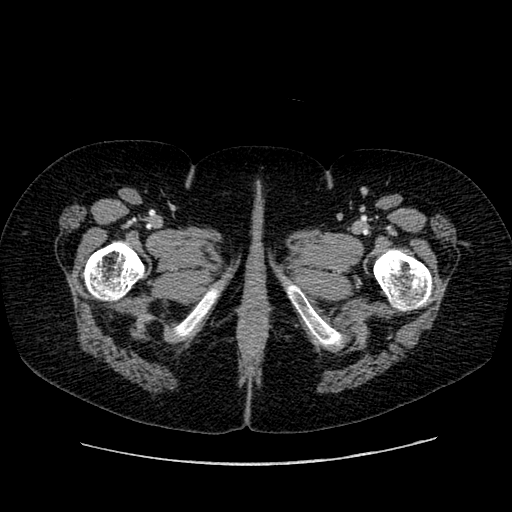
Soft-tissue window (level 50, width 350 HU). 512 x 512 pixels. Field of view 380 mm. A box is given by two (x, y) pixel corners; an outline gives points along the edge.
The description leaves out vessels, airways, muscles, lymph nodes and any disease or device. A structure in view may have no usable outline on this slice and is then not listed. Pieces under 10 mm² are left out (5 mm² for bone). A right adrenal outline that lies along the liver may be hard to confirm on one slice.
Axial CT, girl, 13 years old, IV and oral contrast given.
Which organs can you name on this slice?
Upper right femur and upper left femur.
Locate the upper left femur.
Outline (391, 250) (397, 250) (413, 258) (428, 270) (431, 276) (431, 289) (427, 301) (423, 305) (409, 310) (399, 310) (391, 305) (388, 296) (373, 271) (376, 261).
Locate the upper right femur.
Outline (115, 242) (130, 248) (137, 255) (144, 268) (141, 276) (122, 297) (114, 301) (105, 301) (95, 297) (88, 290) (85, 282) (85, 268) (93, 253).
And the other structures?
- Remaining bones: outline (212, 291) (215, 292) (215, 296) (206, 311) (196, 321) (188, 332) (181, 335) (178, 332) (177, 327) (191, 314) (204, 297) (209, 292); outline (290, 286) (294, 286) (301, 291) (313, 310) (324, 322) (339, 334) (339, 339) (337, 341) (333, 343) (324, 343) (317, 338) (314, 333) (310, 331) (306, 321) (289, 296) (288, 288)
- Body surface (skin): outline (112, 140) (163, 142) (196, 159) (236, 146) (275, 146) (296, 150) (323, 164) (354, 150) (380, 148) (428, 156) (454, 167) (479, 187) (510, 232) (510, 292) (489, 357) (461, 379) (380, 415) (350, 425) (295, 434) (240, 430) (207, 435) (144, 425) (52, 385) (26, 364) (12, 332) (1, 292) (1, 229) (21, 195) (44, 169) (77, 148)